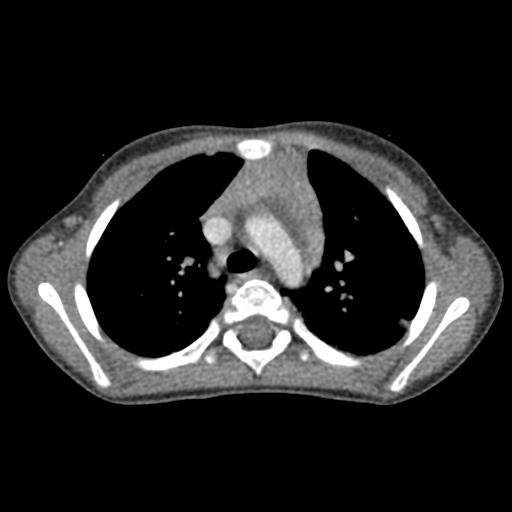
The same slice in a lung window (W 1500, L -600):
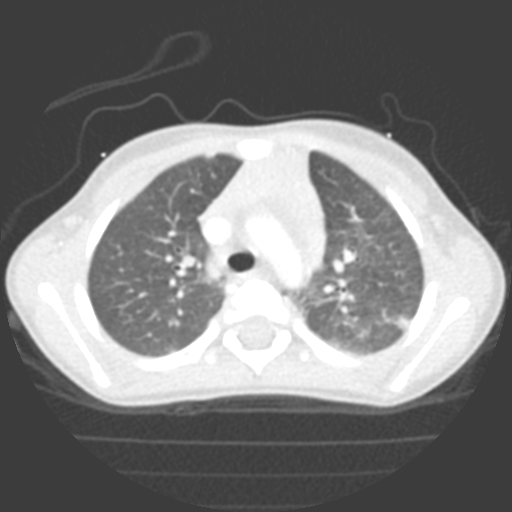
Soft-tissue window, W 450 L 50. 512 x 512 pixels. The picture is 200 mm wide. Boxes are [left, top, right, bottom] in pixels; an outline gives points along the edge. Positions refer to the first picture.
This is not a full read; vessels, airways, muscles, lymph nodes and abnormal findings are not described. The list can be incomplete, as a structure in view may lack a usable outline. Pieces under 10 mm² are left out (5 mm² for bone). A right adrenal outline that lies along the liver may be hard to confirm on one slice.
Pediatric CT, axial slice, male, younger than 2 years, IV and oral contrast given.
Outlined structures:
Spinal canal: [239, 315, 272, 348]. Right lung: outline 218,153 228,153 241,160 233,177 198,217 201,233 209,246 205,263 207,277 215,281 223,278 219,283 224,293 221,307 203,332 180,349 158,356 130,351 104,330 92,307 87,276 94,250 117,212 159,173 194,156 210,157 with a hole 185,255 196,261 179,276 179,264. Left lung: outline 316,150 344,163 371,184 397,213 419,252 423,289 417,309 411,317 398,321 403,331 400,337 378,351 359,353 321,338 309,328 302,309 295,301 293,294 306,287 313,273 321,267 326,244 324,214 308,174 308,157 with a hole 345,249 351,251 355,258 338,273 333,261 342,259. The thymus is at outline 275,155 293,155 303,161 307,182 321,213 323,250 315,266 312,266 309,244 302,226 290,209 275,197 265,197 241,209 200,219 228,188 246,161. Esophagus at [254, 264, 273, 279]. The bones are at outline 41,283 48,283 57,293 70,323 109,382 107,385 104,386 98,383 94,377 88,359 74,339 69,329 60,317 60,315 50,304 40,296 38,292 38,286; [74, 284, 100, 339]; outline 115,201 117,201 118,203 113,214 107,222 89,255 87,255 87,241 92,228 106,208; outline 214,321 218,326 217,334 205,347 195,361 163,370 145,369 139,365 138,363 141,360 156,360 183,350 200,338; outline 229,330 231,330 235,334 235,337 239,342 241,349 245,351 268,350 272,347 273,341 278,333 282,330 285,330 289,333 290,339 285,347 265,363 261,367 260,371 257,372 251,365 243,361 230,348 224,344 224,335; [224, 279, 288, 323]; [238, 140, 270, 159]; outline 297,319 304,328 317,339 337,352 343,354 358,363 356,365 350,366 331,364 318,357 314,350 295,330 294,322; outline 388,189 391,190 401,200 413,216 419,228 422,240 421,244 417,241 409,230 404,220 391,201 387,192; outline 459,297 464,297 467,299 469,302 467,309 458,317 452,320 440,332 421,359 408,374 405,383 398,390 393,390 391,386 394,381 430,340 449,306 454,300; outline 432,282 436,285 436,294 434,306 432,308 430,316 418,335 412,341 405,345 405,342 410,333 410,326 418,312 425,290 428,285. The skin surface is at outline 297,121 349,124 390,140 420,164 491,249 503,278 499,309 482,340 453,372 423,393 390,404 292,394 239,394 154,404 122,404 89,392 46,355 12,302 7,286 8,269 25,240 65,205 107,158 126,144 167,128 185,125 260,126.